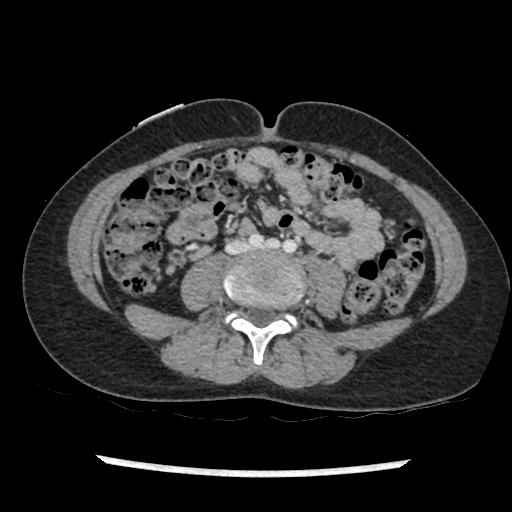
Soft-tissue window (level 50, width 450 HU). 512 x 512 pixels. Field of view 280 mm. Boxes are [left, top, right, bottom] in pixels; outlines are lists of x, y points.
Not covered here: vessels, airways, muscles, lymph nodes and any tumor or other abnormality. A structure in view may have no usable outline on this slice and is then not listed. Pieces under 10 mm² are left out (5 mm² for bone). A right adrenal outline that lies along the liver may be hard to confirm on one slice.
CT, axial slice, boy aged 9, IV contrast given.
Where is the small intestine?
Outline 251,146 271,147 279,161 298,168 301,179 324,205 358,196 367,206 378,209 385,246 371,257 361,258 350,271 332,255 316,251 298,235 278,227 267,227 256,204 259,197 278,208 293,210 313,230 341,235 348,228 346,223 319,217 291,201 268,173 255,185 241,186 235,205 220,217 217,235 209,242 174,243 165,235 159,214 122,208 114,202 131,180 140,176 150,178 159,166 177,158 209,158 227,147 244,149; [238, 216, 257, 235].
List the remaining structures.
Large intestine: outline 119,210 149,212 156,215 161,222 164,250 160,270 153,278 149,291 140,297 124,290 110,275 104,261 102,231 110,217; outline 285,142 291,142 315,151 329,161 344,161 351,164 365,177 364,186 357,192 345,193 333,203 321,201 318,192 304,180 302,169 290,165 278,157 277,149; outline 405,217 421,222 427,232 425,271 419,284 398,316 382,315 378,304 368,315 357,319 355,325 345,325 338,317 338,310 358,263 363,259 373,259 387,248 397,245
Skeleton: [224, 281, 232, 296]; [226, 313, 236, 322]; outline 238,318 242,318 248,321 257,328 263,328 275,321 283,320 289,325 290,330 285,333 276,333 269,339 263,351 262,361 260,364 257,364 254,362 254,348 248,335 245,332 234,328 231,324 235,319; [286, 315, 296, 325]
Outer skin contour: outline 218,98 244,102 267,117 273,117 299,102 329,102 360,110 407,139 472,206 489,229 510,269 510,298 487,363 467,391 444,403 400,413 327,411 248,398 152,403 115,397 93,389 71,376 47,353 28,318 22,272 28,241 50,199 86,162 144,119 179,104